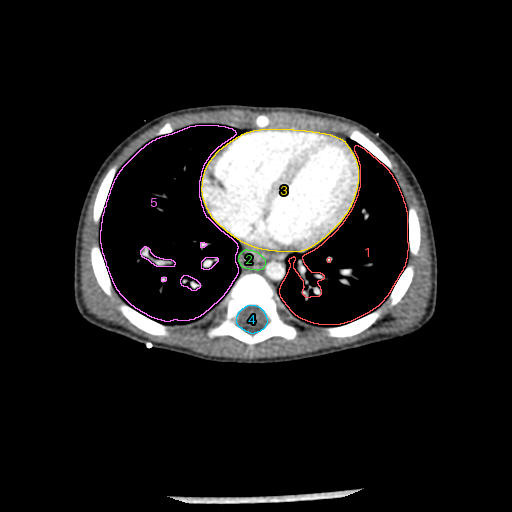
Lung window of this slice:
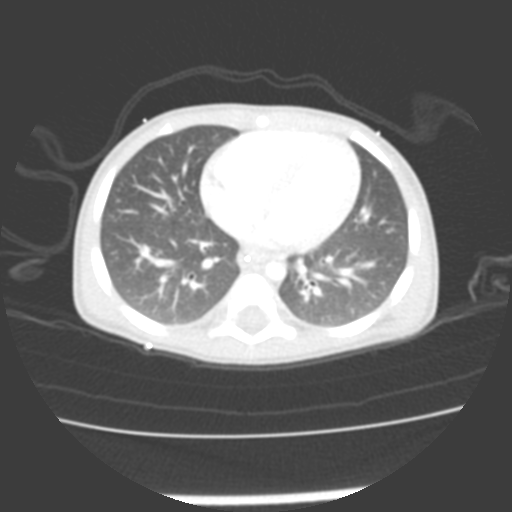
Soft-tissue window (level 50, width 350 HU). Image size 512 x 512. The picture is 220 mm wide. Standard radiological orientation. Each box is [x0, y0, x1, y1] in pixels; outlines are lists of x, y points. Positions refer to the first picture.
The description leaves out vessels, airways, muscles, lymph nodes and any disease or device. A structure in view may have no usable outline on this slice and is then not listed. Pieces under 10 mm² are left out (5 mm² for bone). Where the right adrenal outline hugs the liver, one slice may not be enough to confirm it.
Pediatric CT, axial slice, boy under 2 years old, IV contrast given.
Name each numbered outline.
1: left lung
2: esophagus
3: heart
4: spinal canal
5: right lung
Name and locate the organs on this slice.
- Right lung: outline 195,125 225,126 236,132 204,164 199,196 206,216 237,243 235,261 238,273 224,295 200,316 164,321 135,308 116,289 100,243 102,215 114,179 141,148 156,138 with a hole 145,246 154,256 170,259 174,265 155,265 141,255 140,251 with a hole 206,257 218,260 204,269 201,262 with a hole 184,275 195,279 200,286 192,290 182,285 180,280; 34.6 cm²
- Heart: outline 260,129 330,134 345,141 356,159 358,183 351,206 324,238 307,249 276,251 248,245 220,226 204,203 202,178 211,158 241,134; 28.5 cm²
- Spinal canal: [236, 305, 267, 333]
- Esophagus: [238, 249, 265, 270]
- Left lung: outline 355,145 382,163 399,187 407,211 407,258 390,292 378,306 344,323 313,323 289,309 280,297 279,288 290,266 288,260 294,256 293,267 303,280 302,293 306,297 321,293 317,281 324,276 311,272 302,256 330,236 354,204 360,186 360,165; 22.1 cm²
- Bones: [91, 248, 109, 294]; [93, 169, 114, 220]; outline 123,306 126,306 159,324 163,327 165,332 163,334 157,335 149,333 139,328 132,323 124,314 122,311; [158, 125, 171, 134]; outline 253,274 261,276 271,289 271,299 275,304 278,318 283,324 295,331 295,335 292,338 273,335 258,342 248,343 227,334 211,335 213,330 228,319 228,304 233,298 231,293 239,280 with a hole 249,303 257,304 271,319 270,323 253,337 229,321 231,317; [258, 117, 267, 125]; [330, 313, 377, 337]; outline 355,131 363,135 377,147 387,158 390,164 387,165 363,145 353,139 351,135; [391, 268, 412, 304]; [409, 210, 420, 253]
- Skin surface: outline 214,106 291,106 335,114 366,128 399,157 419,187 435,244 437,291 433,310 422,326 401,337 315,357 275,363 226,363 146,345 99,327 84,316 74,291 74,254 82,210 100,170 129,138 151,122 176,112